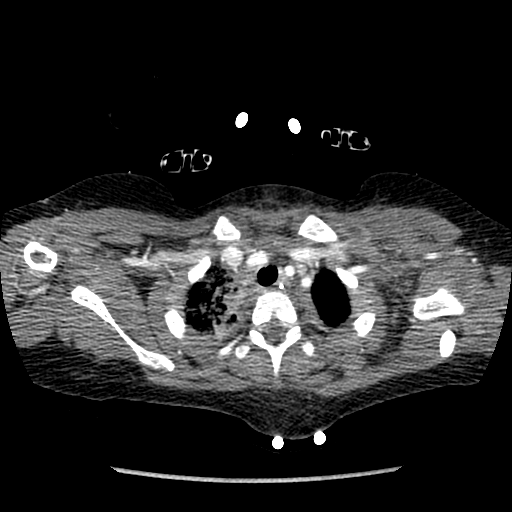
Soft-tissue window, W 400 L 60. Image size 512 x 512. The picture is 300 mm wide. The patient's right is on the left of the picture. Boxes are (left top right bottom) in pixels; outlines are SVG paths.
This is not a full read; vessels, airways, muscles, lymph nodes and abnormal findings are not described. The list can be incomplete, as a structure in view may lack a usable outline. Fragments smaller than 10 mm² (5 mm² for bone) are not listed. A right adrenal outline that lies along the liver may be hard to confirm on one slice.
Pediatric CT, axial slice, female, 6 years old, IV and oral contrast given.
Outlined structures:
Spinal canal: outline M271 320L279 321L285 327V333L279 339L271 340L267 337L265 333V326Z
Esophagus: (272 278 289 292)
Left lung: outline M323 269L329 270L335 274L345 288L349 300V313L346 318L337 325H329L321 319L312 299V284L316 275Z
Bones: outline M32 241L37 242L50 249L56 254L57 260L55 265L49 271L32 269L26 263L23 257V250Z; outline M78 286L87 288L103 300L102 303L114 322L134 343L149 352L160 354L166 357L173 364V368L170 370L163 366L155 367L150 364L143 363L132 347L108 321L103 319L92 309L81 305L72 299L71 293Z; outline M172 310H175L183 320L184 325L180 337H176L170 331L166 322V314Z; outline M205 256L209 258V266L201 276L196 280L191 281L188 278V272L199 263V260H201Z; outline M221 216L224 217L239 232V237L237 239H218L214 230L218 219Z; (236 346 248 357); outline M291 326L299 327L298 333L300 336L297 340L283 351L279 367L275 371L272 363V358L269 352L265 348L255 344L252 341L250 331L253 329L259 332L263 337L264 341L268 345L277 348L285 341L286 333Z; outline M265 291L278 292L284 294L287 297L291 302L296 315V320L293 323L282 321L274 311L271 313L270 318L267 321L258 325L253 322L252 314L256 307V303L258 298Z; outline M309 216H314L326 224L335 234V238L328 241H316L305 237L299 233L300 226Z; (303 343 313 355); (338 269 357 288); outline M362 313H370L374 317L371 328L363 336L358 334V331L354 324L358 318V315Z; outline M441 288L446 290L457 300L462 306L463 311L461 313L439 315L430 319H421L416 317L414 315L413 310L416 299L433 295Z; outline M447 330H449L454 335L455 343L450 354L443 356L440 354L439 344L443 333Z
Skin surface: outline M122 172L159 181L186 206L203 204L234 190L261 184L291 185L342 198L351 195L370 177L385 172L413 174L448 189L510 229V299L482 373L471 383L439 387L384 401L342 417L313 436L283 440L280 436L273 438L255 430L234 417L206 409L125 399H87L43 387L33 379L22 359L1 299V219L19 206L86 178Z